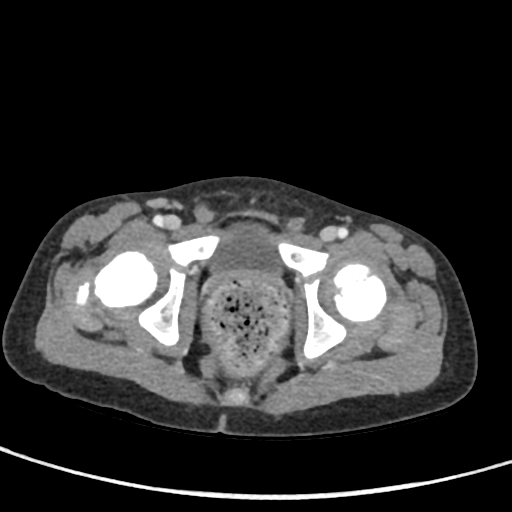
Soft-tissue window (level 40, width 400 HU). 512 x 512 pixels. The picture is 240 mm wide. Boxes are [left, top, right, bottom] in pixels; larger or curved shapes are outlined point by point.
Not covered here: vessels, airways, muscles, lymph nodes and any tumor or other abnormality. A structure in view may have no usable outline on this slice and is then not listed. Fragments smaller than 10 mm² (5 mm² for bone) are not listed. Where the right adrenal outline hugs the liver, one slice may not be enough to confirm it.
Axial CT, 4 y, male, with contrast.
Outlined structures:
Urinary bladder: outline 244,223 263,226 269,231 271,240 281,260 282,267 278,273 239,272 220,274 210,269 212,257 223,242 228,228 232,224
Rectum: outline 237,278 260,278 270,282 285,296 290,311 289,326 282,342 261,369 246,378 234,377 223,367 206,320 206,307 211,294 223,283
Right proximal femur: [76, 282, 88, 304]; outline 123,252 139,252 143,254 152,264 157,275 156,285 151,294 139,303 124,306 107,306 95,292 95,279 98,273 115,256
Left femoral head: outline 352,264 363,264 367,266 369,275 375,275 381,281 385,290 386,299 383,307 374,317 368,320 351,320 339,311 336,304 334,297 340,290 334,283 334,276 342,268
Other bones: outline 171,269 174,269 185,276 182,297 177,314 178,339 175,343 166,345 143,327 138,319 143,311 154,305 167,293 171,280; outline 205,236 215,236 218,239 209,257 204,259 193,259 186,265 181,265 176,262 171,256 171,253 168,248 169,246; outline 281,243 287,243 301,248 325,253 327,254 325,265 322,269 314,273 311,273 307,276 304,276 300,271 290,267 283,260 279,250 279,245; outline 315,280 319,281 317,285 317,302 319,306 327,315 344,328 345,335 341,341 321,354 309,358 304,353 304,345 308,333 308,308 304,285 311,284
Outer skin contour: outline 229,176 268,178 309,190 397,222 436,246 459,280 473,323 477,369 468,392 436,415 376,431 316,439 236,439 169,431 125,413 67,399 24,379 5,362 1,357 1,320 38,246 61,217 85,202 104,196 158,190